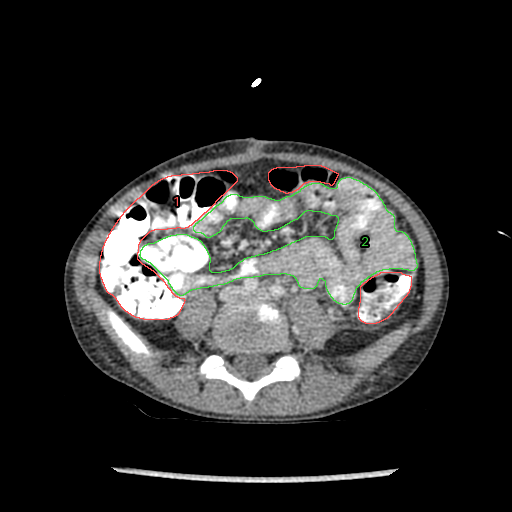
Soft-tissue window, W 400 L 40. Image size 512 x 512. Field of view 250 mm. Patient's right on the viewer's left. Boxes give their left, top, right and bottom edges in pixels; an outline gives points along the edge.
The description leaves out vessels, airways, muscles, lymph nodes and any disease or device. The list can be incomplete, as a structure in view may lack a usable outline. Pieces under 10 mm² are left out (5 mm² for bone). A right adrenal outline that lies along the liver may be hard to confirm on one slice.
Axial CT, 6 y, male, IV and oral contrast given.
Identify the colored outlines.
1: large intestine
2: small intestine
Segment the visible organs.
Small intestine: outline (345, 177) (359, 180) (377, 193) (386, 209) (393, 214) (395, 229) (410, 239) (417, 263) (414, 270) (390, 268) (377, 271) (360, 283) (349, 303) (333, 300) (321, 278) (314, 288) (303, 288) (292, 275) (285, 273) (241, 277) (179, 295) (139, 255) (148, 243) (170, 235) (187, 234) (200, 240) (206, 248) (210, 257) (209, 269) (220, 272) (232, 268) (244, 258) (275, 250) (305, 236) (331, 239) (338, 218) (311, 210) (278, 229) (267, 231) (258, 229) (246, 217) (231, 218) (210, 237) (195, 232) (193, 226) (230, 194) (279, 200) (311, 183) (335, 188). The large intestine is at outline (213, 170) (230, 171) (237, 181) (188, 227) (152, 230) (138, 245) (137, 258) (153, 270) (176, 296) (184, 298) (179, 313) (168, 319) (143, 319) (131, 315) (106, 291) (100, 277) (100, 255) (108, 234) (123, 212) (158, 180) (171, 175); left=268, top=165, right=338, bottom=193; left=358, top=272, right=411, bottom=323. The skeleton is at outline (110, 313) (113, 313) (117, 316) (127, 326) (128, 329) (140, 340) (146, 348) (146, 352) (133, 350) (124, 342) (113, 327) (110, 319); outline (214, 355) (219, 356) (223, 360) (222, 365) (229, 374) (240, 381) (249, 383) (256, 382) (269, 375) (276, 366) (276, 362) (285, 356) (291, 357) (296, 361) (299, 373) (291, 380) (278, 380) (261, 387) (253, 398) (249, 400) (244, 396) (242, 391) (234, 385) (219, 378) (206, 377) (206, 375) (201, 372) (200, 369) (204, 362) (210, 356); left=260, top=304, right=277, bottom=319. The outer skin contour is at outline (236, 138) (305, 142) (350, 156) (398, 186) (419, 207) (435, 231) (449, 278) (445, 312) (419, 366) (388, 393) (316, 421) (224, 423) (179, 411) (135, 391) (101, 371) (80, 346) (66, 308) (64, 272) (70, 251) (84, 227) (119, 190) (149, 170) (190, 150).